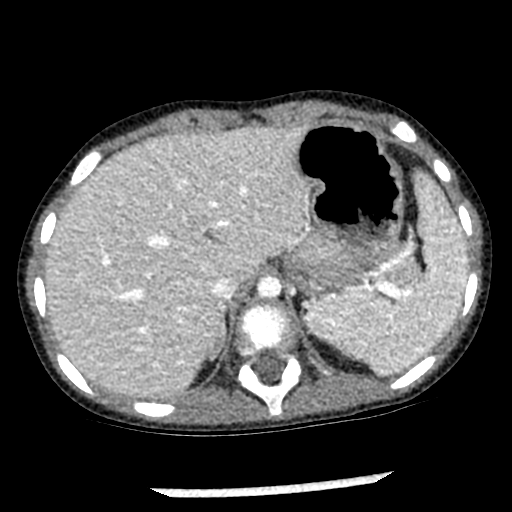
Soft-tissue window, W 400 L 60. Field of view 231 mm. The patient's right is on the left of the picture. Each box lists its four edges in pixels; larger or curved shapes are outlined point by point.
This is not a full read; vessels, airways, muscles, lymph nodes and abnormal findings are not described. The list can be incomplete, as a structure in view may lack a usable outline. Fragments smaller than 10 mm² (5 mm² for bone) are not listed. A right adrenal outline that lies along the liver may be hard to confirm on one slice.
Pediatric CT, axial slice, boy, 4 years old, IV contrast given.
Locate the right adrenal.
At left=209, top=317, right=226, bottom=361.
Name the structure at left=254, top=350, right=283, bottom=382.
Vertebral canal.
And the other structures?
- Liver: outline (296, 126) (307, 126) (299, 134) (294, 152) (297, 172) (306, 186) (303, 232) (271, 253) (243, 280) (236, 282) (223, 276) (213, 282) (210, 293) (224, 302) (225, 310) (191, 382) (171, 393) (142, 397) (106, 389) (84, 375) (60, 347) (50, 321) (45, 289) (48, 249) (61, 213) (72, 195) (111, 156) (156, 136)
- Stomach: outline (329, 120) (357, 122) (378, 134) (401, 172) (403, 218) (399, 236) (379, 250) (379, 264) (375, 269) (347, 287) (310, 295) (287, 276) (282, 267) (281, 253) (288, 250) (297, 264) (317, 266) (335, 261) (344, 251) (336, 241) (313, 227) (310, 221) (311, 187) (296, 162) (297, 145) (303, 131)
- Pancreas: left=295, top=233, right=341, bottom=264; left=379, top=242, right=401, bottom=261; left=389, top=257, right=421, bottom=284
- Left adrenal: left=300, top=306, right=303, bottom=327
- Spleen: outline (419, 168) (426, 171) (442, 191) (465, 242) (468, 256) (465, 291) (448, 333) (415, 362) (380, 376) (314, 336) (306, 325) (305, 317) (313, 303) (325, 298) (369, 292) (397, 301) (410, 293) (411, 286) (426, 270) (421, 252) (423, 242) (416, 231) (418, 211) (412, 188) (412, 174)
- Bone: left=34, top=277, right=46, bottom=315; left=40, top=213, right=56, bottom=243; outline (59, 354) (65, 356) (81, 374) (86, 384) (91, 390) (91, 393) (88, 393) (79, 388) (63, 372) (59, 366) (57, 359); left=71, top=152, right=100, bottom=184; left=134, top=402, right=173, bottom=416; outline (291, 357) (293, 357) (299, 365) (300, 373) (297, 377) (298, 379) (281, 399) (280, 413) (271, 414) (270, 408) (265, 400) (242, 384) (238, 378) (240, 370) (244, 365) (248, 365) (262, 385) (268, 387) (278, 386) (282, 382) (283, 371) (288, 364) (288, 360); left=242, top=306, right=284, bottom=349; outline (430, 356) (434, 357) (435, 359) (432, 365) (418, 378) (403, 387) (393, 388) (391, 386) (396, 380) (403, 376) (414, 366); left=392, top=122, right=415, bottom=141; left=434, top=160, right=450, bottom=181; left=458, top=206, right=471, bottom=235; left=463, top=273, right=477, bottom=314
- Body surface (skin): outline (305, 90) (360, 94) (397, 107) (428, 130) (467, 175) (489, 224) (491, 276) (481, 320) (465, 351) (438, 381) (405, 402) (336, 421) (272, 431) (159, 431) (113, 421) (76, 403) (56, 384) (41, 362) (26, 328) (18, 298) (18, 261) (22, 242) (36, 208) (58, 174) (97, 133) (127, 116) (154, 106) (194, 99) (250, 100)